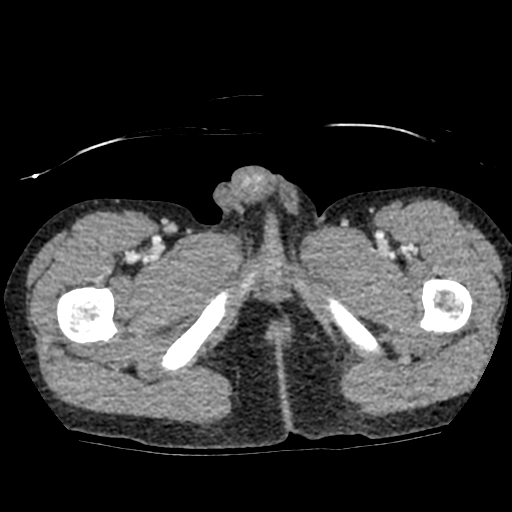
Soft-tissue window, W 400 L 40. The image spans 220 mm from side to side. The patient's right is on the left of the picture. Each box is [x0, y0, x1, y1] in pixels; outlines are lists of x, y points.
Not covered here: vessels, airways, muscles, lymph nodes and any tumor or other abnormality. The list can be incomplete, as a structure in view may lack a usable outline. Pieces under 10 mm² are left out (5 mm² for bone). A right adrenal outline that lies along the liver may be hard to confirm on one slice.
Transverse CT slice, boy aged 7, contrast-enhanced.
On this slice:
- Right proximal femur: outline 86,287 107,288 111,292 111,320 116,332 107,339 78,342 70,339 60,328 57,312 60,298 68,292
- Gonads (testes): [215, 186, 235, 207]; [280, 183, 297, 203]
- Left proximal femur: [420, 279, 471, 332]
- Other bones: outline 222,292 226,294 223,315 195,353 187,362 175,369 168,369 162,365 163,357 171,345 196,322 211,301; outline 330,300 335,300 365,328 374,338 377,344 375,349 365,349 352,340 334,317 334,314 329,306
- Skin surface: outline 247,167 274,172 315,201 326,204 371,190 414,186 446,189 476,204 510,236 511,272 507,299 510,304 479,379 447,421 431,429 388,438 293,439 254,448 190,450 154,447 82,433 67,425 52,409 26,367 2,301 5,284 33,236 62,210 94,199 163,201 207,217 215,207 211,192 216,184